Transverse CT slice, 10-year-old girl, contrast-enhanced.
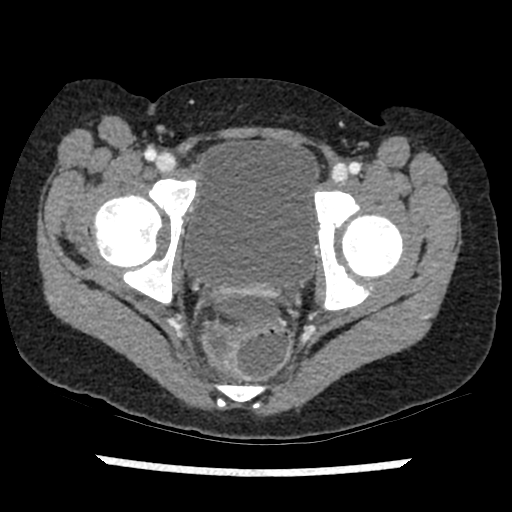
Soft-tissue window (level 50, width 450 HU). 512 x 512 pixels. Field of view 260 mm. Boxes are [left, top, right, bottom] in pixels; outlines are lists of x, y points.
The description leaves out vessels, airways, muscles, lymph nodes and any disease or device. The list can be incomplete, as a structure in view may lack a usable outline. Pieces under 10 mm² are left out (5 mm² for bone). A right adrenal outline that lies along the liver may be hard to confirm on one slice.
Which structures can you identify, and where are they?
Bladder: outline 239,141 292,143 308,151 315,160 317,176 312,194 314,259 311,274 301,283 214,286 198,281 186,269 186,237 202,160 215,146. The rectum is at outline 265,321 277,322 286,327 291,334 291,355 286,365 277,373 261,380 241,380 220,372 207,359 202,340 211,325 248,327. The uterus with cervix is at [220, 287, 279, 298]. Head of the right femur: outline 124,194 137,194 147,199 158,211 162,220 162,225 156,234 154,254 146,262 134,267 120,267 107,262 99,254 96,242 94,217 97,210 108,200. Head of the left femur: outline 370,212 381,214 392,220 403,239 403,252 399,263 391,273 379,278 363,277 355,273 346,263 341,247 342,234 350,221 360,214. The remaining bones are at outline 162,179 193,180 196,183 195,194 181,217 182,230 177,241 171,272 171,299 167,303 154,299 132,287 123,278 128,271 139,269 153,260 163,259 168,250 171,240 170,217 149,195 156,182; [218, 385, 263, 401]; [218, 399, 225, 406]; outline 318,191 341,191 349,194 359,207 334,229 333,234 333,251 337,263 343,266 347,275 357,285 362,286 368,292 360,303 353,306 332,310 327,309 324,305 326,284 319,247 320,223 314,200 314,195. Body surface (skin): outline 213,78 264,78 299,84 321,92 366,117 377,116 393,107 414,107 446,119 468,138 483,162 489,181 498,229 501,293 489,351 477,371 462,386 435,401 346,431 290,440 243,440 211,437 135,417 98,400 52,385 29,366 18,348 1,300 1,211 22,153 42,116 61,91 83,79 104,79 144,96 157,96 183,84.